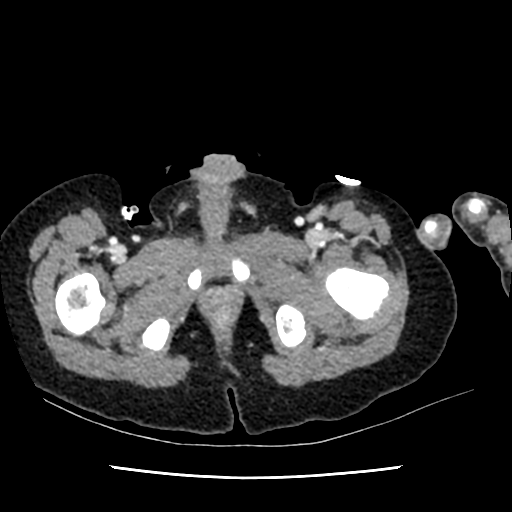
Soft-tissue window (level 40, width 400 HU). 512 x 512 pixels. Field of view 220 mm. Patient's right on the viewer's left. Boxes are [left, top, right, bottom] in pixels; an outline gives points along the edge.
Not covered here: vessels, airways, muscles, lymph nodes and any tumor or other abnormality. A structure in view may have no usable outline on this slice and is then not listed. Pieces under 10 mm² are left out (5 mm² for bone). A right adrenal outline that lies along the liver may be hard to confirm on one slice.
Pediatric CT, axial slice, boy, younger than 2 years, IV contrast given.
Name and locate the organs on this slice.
Right proximal femur at [55, 274, 105, 335]. Left proximal femur at [325, 268, 389, 320]. Other bones at [142, 318, 169, 350]; [188, 269, 201, 289]; [232, 260, 249, 280]; [276, 305, 306, 346]; [425, 221, 436, 233]; [469, 199, 483, 213]. Outer skin contour: outline 212,156 229,156 276,180 302,205 311,199 318,187 331,181 368,186 417,216 442,212 468,194 494,198 510,210 507,214 511,229 510,277 472,241 456,238 445,253 455,290 455,319 443,350 414,381 342,419 307,423 269,433 234,430 217,435 190,435 156,431 99,417 47,393 30,374 1,306 4,302 0,271 1,228 42,193 73,178 91,174 106,176 119,187 122,194 119,211 126,221 148,224 152,219 149,207 152,198.